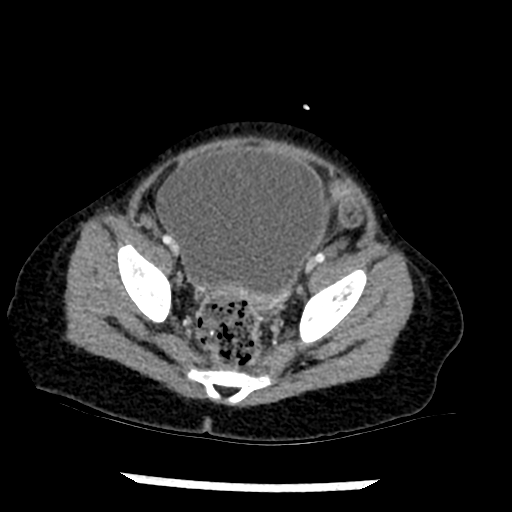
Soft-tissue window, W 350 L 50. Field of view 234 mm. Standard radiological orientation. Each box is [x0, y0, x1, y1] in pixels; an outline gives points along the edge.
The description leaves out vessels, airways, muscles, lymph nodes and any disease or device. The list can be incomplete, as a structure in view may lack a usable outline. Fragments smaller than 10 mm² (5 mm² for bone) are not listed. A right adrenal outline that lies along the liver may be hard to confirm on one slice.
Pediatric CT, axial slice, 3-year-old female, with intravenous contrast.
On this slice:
| Structure | Location |
|---|---|
| Urinary bladder | outline 236,146 268,147 306,162 317,172 327,201 321,236 303,261 292,287 272,297 261,297 236,285 209,288 194,285 187,276 175,239 162,225 156,212 156,195 176,169 203,154 |
| Rectum | outline 212,291 236,293 254,309 260,324 261,352 253,364 237,369 222,367 212,361 197,343 194,337 195,311 201,299 |
| Large intestine | [328, 176, 365, 228] |
| Skeleton | outline 127,245 130,245 144,259 156,267 164,275 170,286 170,306 167,315 162,321 159,322 149,318 136,305 123,284 118,266 118,252 120,248; outline 192,370 198,372 229,371 244,374 251,378 257,379 261,377 267,377 269,383 263,387 252,390 239,401 232,402 230,401 230,398 241,389 239,386 213,383 212,386 218,394 218,397 212,397 208,394 206,391 206,387 201,382 189,377 188,374; outline 358,271 363,273 365,280 353,307 321,337 310,342 305,342 300,334 300,322 306,304 311,298 |
| Outer skin contour | outline 240,120 294,124 337,147 367,178 400,234 449,283 461,311 461,334 441,369 431,397 415,413 358,433 306,443 234,443 163,433 122,423 46,391 29,372 12,331 10,303 19,273 39,242 63,220 118,185 174,142 202,128 |